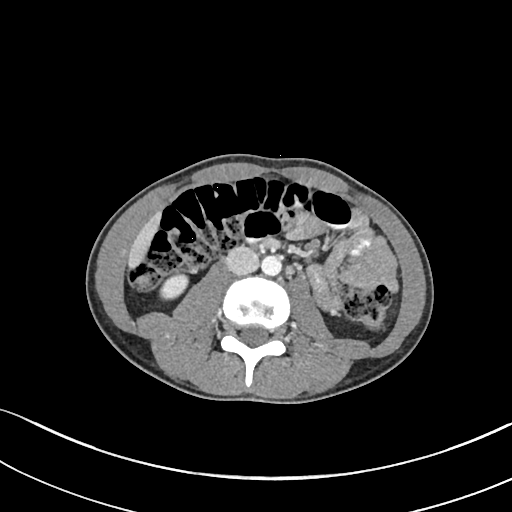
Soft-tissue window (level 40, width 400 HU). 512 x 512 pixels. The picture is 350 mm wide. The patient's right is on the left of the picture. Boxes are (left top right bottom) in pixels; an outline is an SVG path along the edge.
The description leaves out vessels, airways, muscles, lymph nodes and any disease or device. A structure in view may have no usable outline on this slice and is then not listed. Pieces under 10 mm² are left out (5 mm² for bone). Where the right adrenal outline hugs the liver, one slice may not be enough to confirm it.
Axial CT, 16 y, boy, contrast given.
Structures:
[{"structure": "large intestine", "location": ["outline M252 176L265 178L266 193L259 209L243 215L240 243L199 272L177 271L167 275L152 291L138 293L128 284L127 271L134 270L143 261L163 208L181 191L198 184Z", "outline M378 284H384L389 289L392 294V301L381 328L379 331H373L367 329L358 321L346 318L342 311L341 301L344 294L350 289L372 291Z"]},
{"structure": "liver", "location": ["outline M159 210L161 211L159 221L149 241L143 258L139 264L132 269L128 265V256L130 248L142 227Z"]},
{"structure": "right kidney", "location": ["outline M180 273L186 274L188 276L187 287L175 299L170 301H163L159 295L160 286L170 276Z"]},
{"structure": "small intestine", "location": ["outline M268 179L300 182L338 194L363 211L372 228L385 238L397 260L398 291L394 293L384 282H377L371 289L349 287L340 298L338 313L323 311L314 299L305 267L316 262L324 263L340 231H326L303 240H291L276 234L246 242L244 215L262 208L268 192Z"]},
{"structure": "bones", "location": ["outline M225 336H232L250 348H256L268 342L278 340L283 344L285 349L279 355H265L261 357L256 362L253 368L251 382L248 385L246 383V365L243 358L238 353L227 351L222 347V339Z", "outline M245 278H263L274 282L285 291L289 303V314L281 324L274 327H266L259 323H238L226 316L223 307L226 293L235 282Z"]},
{"structure": "skin surface", "location": ["outline M226 154L307 158L324 162L376 192L407 221L421 242L429 263L433 303L422 336L400 363L364 385L313 401H222L198 397L160 381L131 363L110 343L94 319L86 294L88 260L101 230L122 205L144 188L192 164Z"]}]